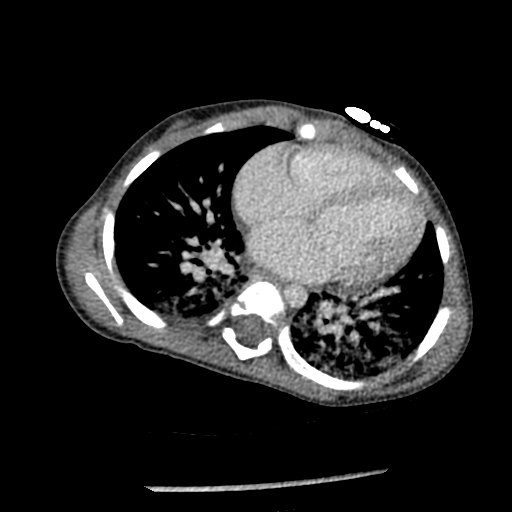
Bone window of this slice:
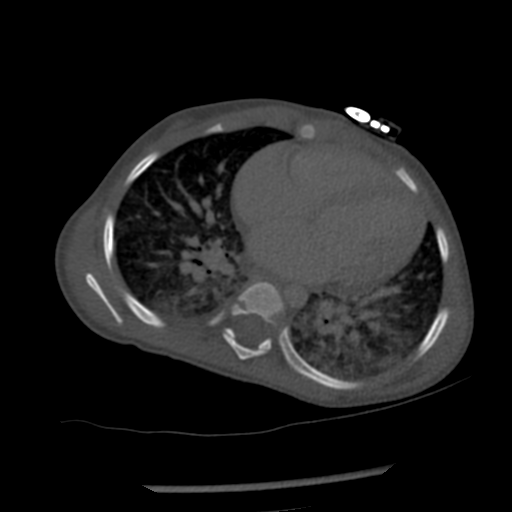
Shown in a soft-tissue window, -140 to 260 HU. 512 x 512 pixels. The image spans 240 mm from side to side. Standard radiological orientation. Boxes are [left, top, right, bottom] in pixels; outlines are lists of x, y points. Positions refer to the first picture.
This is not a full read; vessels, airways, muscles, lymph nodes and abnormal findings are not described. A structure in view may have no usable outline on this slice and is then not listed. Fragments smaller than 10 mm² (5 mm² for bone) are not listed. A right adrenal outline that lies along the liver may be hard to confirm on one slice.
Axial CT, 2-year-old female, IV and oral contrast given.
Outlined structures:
- Spinal canal: [236, 316, 269, 347]
- Right lung: outline 258,122 285,128 293,137 257,153 237,176 233,202 245,241 242,283 214,313 203,319 179,320 160,315 130,293 116,270 114,213 121,195 164,151 177,143 200,134
- Left lung: outline 428,224 435,231 445,284 441,304 418,346 385,371 365,378 346,378 309,363 294,347 291,326 310,295 319,297 315,312 317,328 323,333 338,334 349,321 350,303 366,301 379,293 382,283 415,249
- Heart: outline 288,142 329,143 358,148 380,162 407,189 421,207 423,226 415,249 402,266 372,279 303,284 273,274 249,254 236,225 232,186 240,170 255,155 269,145
- Esophagus: [250, 266, 285, 289]
- Bones: outline 88,272 91,273 97,280 105,296 122,319 122,322 120,324 118,324 107,306 99,296 87,284 85,280 85,275; [102, 214, 113, 268]; outline 119,289 132,296 142,305 153,312 162,322 163,326 157,328 148,325 139,319 126,303 124,296; outline 152,152 155,152 157,154 157,157 127,184 125,181 133,167 141,159; [207, 123, 223, 132]; [210, 312, 223, 325]; outline 225,328 230,328 235,335 234,339 240,345 246,348 256,350 258,348 258,345 268,338 271,340 271,347 266,352 260,355 240,359 234,349 223,336; [231, 282, 283, 322]; outline 286,326 288,328 288,337 293,349 310,366 333,378 356,383 357,385 355,387 346,389 330,388 296,371 288,363 278,340 280,331; [300, 124, 314, 138]; [394, 167, 417, 192]; outline 444,309 449,311 450,313 443,330 434,344 422,355 418,356 421,343 438,313; [436, 228, 450, 261]
- Skin surface: outline 244,99 280,100 338,111 349,120 396,141 429,174 454,222 472,300 472,326 467,345 456,364 439,381 419,392 390,401 350,407 324,406 114,341 90,328 73,310 64,295 56,269 58,241 73,214 122,155 152,127 189,108